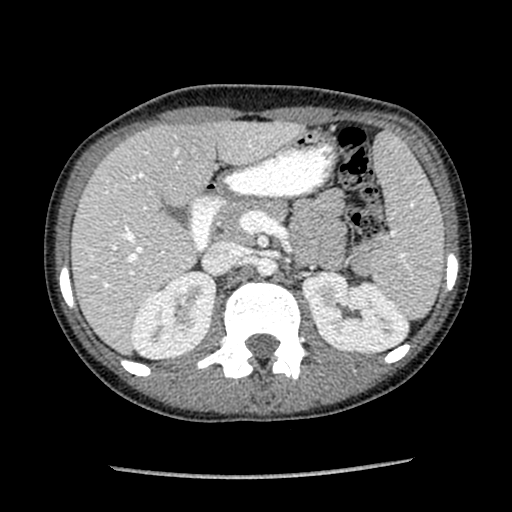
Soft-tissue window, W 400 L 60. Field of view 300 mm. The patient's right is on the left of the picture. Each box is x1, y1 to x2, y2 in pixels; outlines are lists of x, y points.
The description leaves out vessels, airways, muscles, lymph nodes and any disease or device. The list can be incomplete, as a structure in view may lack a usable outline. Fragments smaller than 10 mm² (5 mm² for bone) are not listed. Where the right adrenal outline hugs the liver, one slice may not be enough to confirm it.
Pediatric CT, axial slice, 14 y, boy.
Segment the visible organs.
Liver at outline [214, 121, 287, 121, 305, 127, 260, 159, 231, 163, 218, 155, 209, 181, 194, 198, 180, 203, 161, 201, 166, 211, 187, 232, 197, 256, 183, 272, 140, 298, 130, 328, 132, 352, 124, 355, 96, 333, 78, 302, 71, 265, 78, 204, 96, 167, 132, 135, 160, 125]. The right kidney is at outline [193, 271, 206, 272, 216, 285, 207, 334, 197, 346, 178, 356, 156, 359, 141, 355, 133, 342, 133, 326, 141, 302, 150, 293]. The gallbladder is at outline [165, 201, 173, 204, 185, 204, 188, 221, 187, 229, 167, 209, 164, 204]. Duodenum: outline [214, 178, 216, 178, 220, 184, 238, 200, 222, 209, 214, 218, 211, 223, 207, 245, 204, 251, 199, 254, 191, 237, 191, 217, 188, 204, 196, 199]. Pancreas: outline [244, 199, 284, 201, 287, 203, 285, 217, 282, 221, 280, 221, 260, 208, 251, 208, 242, 212, 237, 219, 237, 225, 243, 232, 250, 234, 255, 238, 253, 245, 247, 245, 230, 239, 214, 236, 213, 227, 220, 214]; outline [383, 234, 386, 234, 388, 236, 388, 244, 373, 258, 369, 273, 358, 274, 354, 272, 349, 266, 349, 257, 352, 246, 365, 240, 373, 239]. Stomach: outline [312, 129, 334, 134, 337, 144, 335, 169, 318, 189, 295, 197, 256, 197, 233, 193, 221, 182, 219, 177, 223, 173, 261, 162, 301, 133]. Spinal canal: x1=245 y1=333 x2=279 y2=359. Small intestine: outline [331, 187, 337, 188, 345, 196, 345, 203, 340, 213, 344, 230, 341, 266, 339, 269, 325, 268, 315, 264, 307, 267, 296, 266, 294, 264, 295, 249, 288, 231, 292, 204, 296, 200, 313, 198]. Left kidney at outline [314, 272, 341, 274, 350, 286, 362, 282, 375, 285, 406, 317, 409, 323, 407, 336, 388, 349, 373, 353, 346, 352, 330, 344, 319, 331, 304, 292, 304, 282]. Large intestine: outline [347, 125, 365, 130, 368, 159, 382, 204, 384, 228, 380, 233, 369, 237, 363, 237, 353, 231, 345, 218, 348, 205, 360, 199, 342, 187, 338, 180, 342, 160, 339, 134, 341, 129]. The spleen is at outline [385, 129, 397, 134, 415, 157, 432, 187, 443, 219, 444, 251, 439, 288, 431, 307, 420, 318, 408, 317, 372, 279, 375, 258, 390, 245, 386, 200, 373, 158, 376, 136]. Bones: outline [64, 268, 68, 272, 72, 292, 73, 304, 71, 306, 66, 302, 60, 288, 59, 278, 61, 271]; outline [124, 360, 143, 364, 149, 369, 150, 372, 145, 376, 139, 376, 134, 373, 131, 373, 121, 364]; outline [247, 283, 275, 284, 288, 291, 296, 301, 300, 320, 297, 336, 303, 338, 300, 345, 304, 354, 295, 379, 291, 375, 274, 372, 273, 364, 277, 360, 275, 351, 280, 341, 270, 333, 253, 333, 244, 341, 252, 354, 247, 359, 252, 367, 247, 375, 226, 377, 223, 366, 218, 362, 198, 367, 199, 361, 221, 348, 221, 341, 227, 334, 224, 319, 227, 303, 234, 292]; x1=385 y1=344 x2=409 y2=362; x1=446 y1=254 x2=457 y2=289. The skin surface is at outline [224, 83, 311, 86, 390, 102, 421, 119, 449, 154, 463, 188, 469, 215, 471, 270, 467, 292, 453, 324, 433, 354, 409, 379, 388, 393, 345, 411, 309, 419, 223, 423, 181, 421, 149, 411, 114, 392, 87, 367, 64, 335, 46, 288, 44, 229, 52, 191, 67, 160, 93, 132, 147, 100, 187, 86].